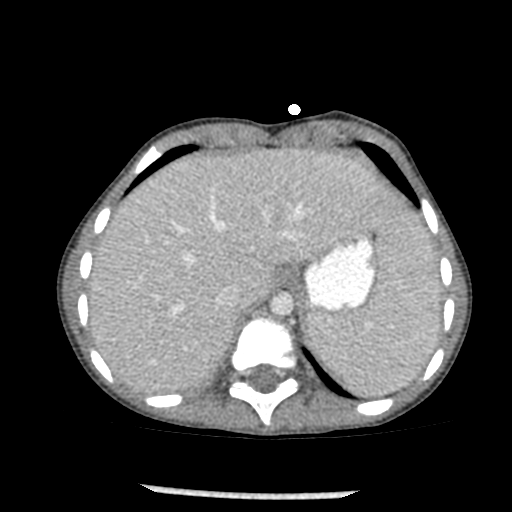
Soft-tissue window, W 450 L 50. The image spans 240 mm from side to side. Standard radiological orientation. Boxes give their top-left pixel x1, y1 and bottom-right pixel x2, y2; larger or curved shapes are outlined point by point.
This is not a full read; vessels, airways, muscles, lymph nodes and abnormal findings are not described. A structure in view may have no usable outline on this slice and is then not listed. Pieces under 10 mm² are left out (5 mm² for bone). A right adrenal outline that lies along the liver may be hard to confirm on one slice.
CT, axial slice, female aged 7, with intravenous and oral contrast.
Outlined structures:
| Structure | Location |
|---|---|
| Spinal canal | x1=251 y1=364 x2=279 y2=390 |
| Right lung | outline [181, 146, 192, 146, 194, 148, 165, 163, 137, 182, 139, 176, 151, 164, 168, 151, 173, 148] |
| Left lung | outline [308, 355, 342, 390, 341, 393, 338, 393, 331, 389, 322, 380, 313, 363, 309, 359]; outline [365, 143, 377, 146, 392, 159, 411, 187, 416, 198, 415, 202, 401, 191, 382, 172, 365, 152, 363, 149, 363, 144] |
| Esophagus | x1=276 y1=264 x2=300 y2=287 |
| Liver | outline [270, 149, 325, 152, 362, 166, 420, 219, 433, 244, 435, 263, 425, 263, 386, 237, 372, 232, 348, 231, 305, 261, 283, 261, 278, 265, 271, 286, 237, 320, 220, 363, 202, 386, 176, 391, 131, 388, 104, 359, 94, 341, 89, 322, 90, 273, 112, 214, 125, 197, 179, 158, 194, 154, 235, 156] |
| Spleen | outline [377, 238, 397, 246, 422, 264, 436, 268, 440, 317, 435, 346, 420, 373, 399, 389, 363, 397, 339, 380, 324, 363, 308, 336, 305, 320, 310, 311, 355, 313, 366, 307, 376, 284] |
| Stomach | outline [354, 233, 364, 235, 374, 250, 374, 278, 368, 297, 355, 309, 310, 306, 302, 296, 304, 274, 308, 266, 322, 251] |
| Bones | x1=78 y1=294 x2=87 y2=325; x1=79 y1=251 x2=92 y2=278; x1=91 y1=350 x2=112 y2=381; x1=94 y1=208 x2=110 y2=233; x1=135 y1=146 x2=160 y2=173; x1=146 y1=394 x2=181 y2=407; outline [290, 378, 297, 383, 296, 390, 281, 400, 273, 408, 270, 415, 269, 424, 266, 424, 261, 419, 257, 411, 249, 402, 232, 396, 229, 391, 234, 383, 242, 382, 257, 392, 268, 394, 273, 392, 282, 382]; x1=232 y1=318 x2=294 y2=370; x1=357 y1=399 x2=392 y2=415; x1=422 y1=200 x2=437 y2=233; x1=423 y1=349 x2=443 y2=379; x1=440 y1=257 x2=452 y2=285; x1=443 y1=299 x2=454 y2=330 |
| Skin surface | outline [323, 112, 353, 114, 394, 136, 409, 155, 457, 242, 471, 283, 471, 313, 461, 347, 444, 378, 426, 398, 391, 421, 304, 438, 256, 439, 223, 431, 182, 427, 145, 417, 116, 401, 80, 363, 58, 309, 57, 277, 62, 256, 87, 211, 137, 152, 168, 128, 199, 118, 230, 117, 275, 122, 287, 118, 302, 119] |